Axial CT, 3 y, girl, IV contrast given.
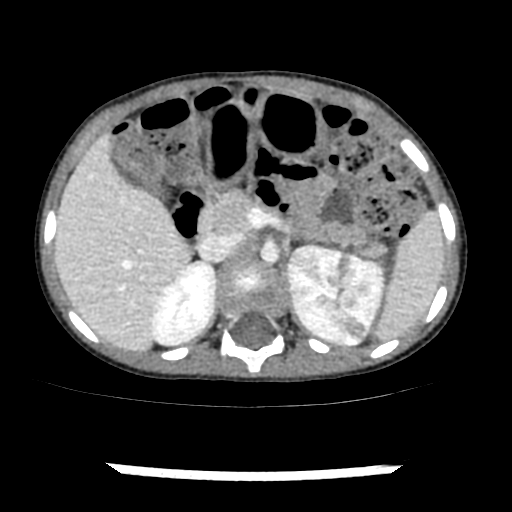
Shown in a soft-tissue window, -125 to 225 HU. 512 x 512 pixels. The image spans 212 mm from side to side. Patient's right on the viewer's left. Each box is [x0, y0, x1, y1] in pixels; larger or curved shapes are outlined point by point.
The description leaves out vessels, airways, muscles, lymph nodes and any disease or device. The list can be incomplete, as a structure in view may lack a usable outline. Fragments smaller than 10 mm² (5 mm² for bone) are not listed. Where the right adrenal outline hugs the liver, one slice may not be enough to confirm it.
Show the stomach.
Outline 272,90 296,94 314,106 319,122 317,148 302,157 289,157 257,140 243,175 227,183 215,183 208,172 206,160 209,114 230,101 254,108; 12.1 cm².
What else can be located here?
- Liver: outline 102,134 108,136 106,155 115,174 129,187 157,202 190,249 187,262 155,298 149,319 152,344 143,351 124,349 96,333 73,306 56,270 55,240 62,195 75,167; 29.7 cm²
- Gallbladder: outline 110,154 115,156 126,166 155,184 158,188 158,194 150,195 144,193 133,188 125,182 112,166 109,159; 1.3 cm²
- Large intestine: outline 248,83 265,86 255,105 231,98 217,103 207,112 203,126 203,173 191,183 180,186 160,183 128,165 111,148 113,125 122,118 134,117 154,102 184,96 207,86; outline 325,102 353,110 382,132 410,162 426,207 401,237 389,239 371,234 357,217 349,187 316,163 315,156 322,139 321,107; 28.4 cm²
- Right kidney: outline 197,261 210,264 215,272 216,296 211,318 199,334 185,343 174,346 162,345 154,339 151,329 158,298 163,289 183,268; 6.9 cm²
- Duodenum: outline 184,188 194,189 204,195 206,198 206,201 202,207 202,215 208,232 195,243 191,243 180,234 170,213 170,209 174,204 178,193; 2.6 cm²
- Pancreas: outline 233,192 242,192 250,200 246,214 246,222 253,231 251,235 238,232 217,233 212,231 206,222 204,213 206,204 220,196; [359, 242, 388, 258]; 3.4 cm²
- Small intestine: outline 258,145 282,158 311,160 321,171 342,183 351,195 357,222 368,234 361,246 351,251 293,239 285,233 280,221 245,191 236,189 219,194 216,186 232,184 245,176; 13.4 cm²
- Spinal canal: outline 251,309 257,309 263,312 274,328 272,338 259,347 249,347 241,345 236,342 231,336 232,325 237,318 243,312
- Left kidney: outline 305,244 347,252 383,270 383,292 369,333 360,344 345,346 326,341 300,321 290,295 287,266 292,251; 13.1 cm²
- Spleen: outline 431,210 437,217 444,245 444,267 437,291 410,332 390,340 379,339 374,335 374,330 382,313 398,246; 9.1 cm²
- Bones: [44, 212, 56, 242]; [69, 312, 97, 341]; [162, 347, 187, 360]; outline 225,331 228,333 236,346 244,347 253,351 257,351 262,347 271,344 279,335 282,338 283,346 279,353 275,353 268,356 261,363 258,371 251,371 248,365 241,358 231,356 227,353 222,354 222,339; [238, 275, 256, 288]; [309, 339, 328, 353]; [371, 340, 398, 357]; [401, 140, 428, 171]; [426, 287, 446, 321]; [438, 204, 455, 240]
- Skin surface: outline 247,71 318,75 373,94 417,133 447,176 465,225 465,278 457,303 443,327 404,359 364,374 290,383 150,378 124,371 93,355 65,330 48,305 35,265 36,215 49,172 79,125 114,98 165,79 189,74